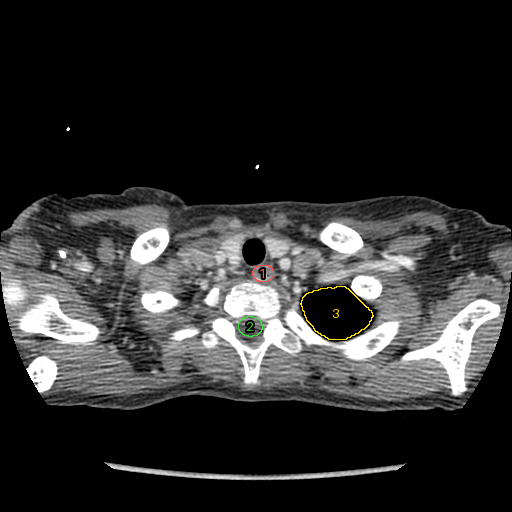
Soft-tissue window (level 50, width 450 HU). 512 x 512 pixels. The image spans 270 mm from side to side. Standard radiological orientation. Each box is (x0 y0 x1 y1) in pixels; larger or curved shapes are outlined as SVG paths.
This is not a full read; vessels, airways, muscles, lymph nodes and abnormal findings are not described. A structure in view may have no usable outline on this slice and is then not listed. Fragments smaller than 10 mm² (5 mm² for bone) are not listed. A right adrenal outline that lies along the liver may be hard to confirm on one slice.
Transverse CT slice, 12 y, male, IV contrast given.
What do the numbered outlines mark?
1: esophagus
2: spinal canal
3: left lung
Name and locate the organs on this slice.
[{"structure": "spinal canal", "location": ["outline M247 316H252L260 320L262 324V329L257 335L248 336L242 334L239 331V321Z"]},
{"structure": "left lung", "location": ["outline M336 286L348 288L371 310L373 315L364 329L346 339H328L315 331L306 320L300 304L306 293L320 288H333Z"]},
{"structure": "esophagus", "location": ["(252 265 273 281)"]},
{"structure": "bones", "location": ["(3 283 24 304)", "outline M46 295L55 298L62 313L69 318L94 326L98 331L95 338L85 343H62L57 338L38 332H27L23 330L19 326L20 319L26 312L40 304L44 299L43 296Z", "outline M40 356H45L53 361L57 368L55 379L49 388L43 391L39 390L37 387L38 382L31 377L27 369L30 364Z", "outline M158 227L164 228L168 234V242L163 251L157 257L146 263H140L132 259L131 249L138 237L143 233Z", "outline M157 291H165L169 293L177 300V303L170 308L159 312H152L146 309L141 301L143 294L154 293Z", "(173 329 197 340)", "(199 333 217 347)", "(205 287 218 305)", "outline M291 310L300 316L315 334L331 345L308 344L303 340L299 350L291 353L271 343L262 356L257 380L254 383H247L240 355L227 340L213 330L212 323L218 318L226 319L234 327L235 337L243 345L256 349L265 339L263 333L268 320L277 318L286 329L289 326L285 318Z", "outline M244 283L258 284L260 286L269 287L276 292L279 308L275 315L266 318H261L254 314H244L234 317L224 309L226 296L231 292L232 288Z", "outline M331 223H339L351 228L361 238L363 244L362 246L353 253L345 254L333 249L324 243L321 240L320 235Z", "outline M390 321H396L398 323L396 333L389 343L369 357L363 359L351 358L344 353V350L342 348L335 347L333 345H341L353 340L381 324Z", "outline M357 276H372L376 279L381 285V291L379 295L375 298H365L358 295L351 287L352 281Z", "outline M480 299L497 304L500 310L497 316L486 320L476 328L472 336L471 351L464 368L465 389L454 394L450 387L447 371L438 360L433 358L404 360L402 358L409 352L436 342L448 322L466 306Z"]},
{"structure": "skin surface", "location": ["outline M136 187L165 190L190 202L207 204L341 202L382 196H420L473 211L509 228L510 301L491 355L476 385L462 404L449 410L370 412L300 401H239L210 396L179 397L132 410L51 403L40 393L26 369L1 302V230L29 205L46 196L113 193Z"]}]